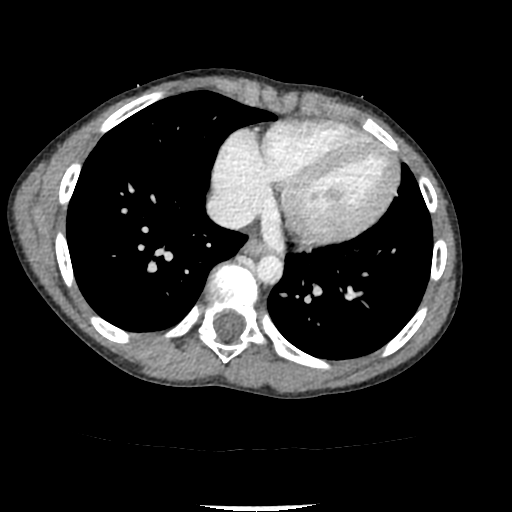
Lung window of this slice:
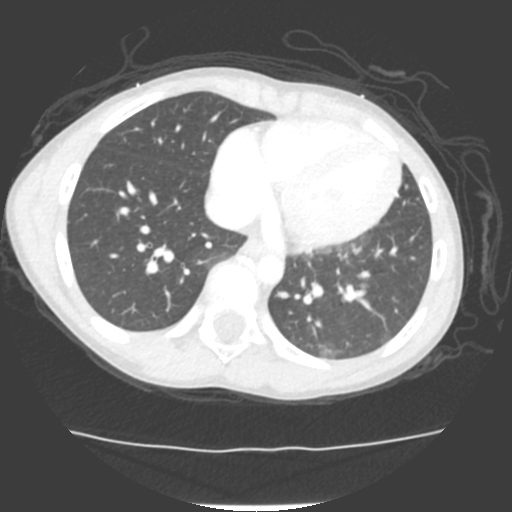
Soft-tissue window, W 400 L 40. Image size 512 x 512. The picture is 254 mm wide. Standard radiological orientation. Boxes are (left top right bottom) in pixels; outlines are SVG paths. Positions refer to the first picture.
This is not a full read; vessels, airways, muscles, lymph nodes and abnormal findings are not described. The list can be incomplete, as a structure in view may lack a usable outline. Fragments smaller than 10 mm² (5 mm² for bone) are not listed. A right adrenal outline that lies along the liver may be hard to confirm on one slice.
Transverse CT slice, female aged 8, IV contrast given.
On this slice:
Vertebral canal: outline M222 310L239 312L245 318L244 329L241 334L235 339H224L220 337L214 329L212 319L217 312Z
Right lung: outline M201 90L273 115L272 119L248 123L231 131L217 148L209 170V183L203 200L205 214L220 228L238 232L246 239L232 255L212 265L195 302L176 323L151 331H131L105 319L80 290L66 233L68 207L86 159L105 134L165 98Z with a hole M164 244L174 258L170 262L157 258L158 270L147 274L145 265L151 254Z
Left lung: outline M404 166L417 183L431 223L429 276L417 307L390 339L368 353L343 359L307 353L280 332L268 310V297L284 275L287 256L302 253L310 256L314 250L349 242L377 224L398 196Z with a hole M313 281L324 292L310 304H305L303 296L311 289Z with a hole M349 283L365 292L362 298L370 305L369 310L356 300L348 302L343 298L337 287L344 288Z
Heart: outline M288 116L352 123L398 157L399 182L393 197L383 213L357 235L304 249L277 252L260 239L225 227L208 215L206 204L212 168L225 140L241 128Z
Esophagus: (241 240 265 260)
Bone: outline M58 234L62 235L67 245L72 270V280L70 285H68L65 282L57 260L55 242Z; outline M73 164L79 165V172L70 197L67 201L62 203L59 199V187L66 170Z; outline M93 317L100 318L122 330L128 335L127 341L124 343H119L104 337L94 327L91 322V319Z; outline M153 93H159L160 96L109 129L105 131L101 130L102 124L115 111L131 101Z; (166 307 198 336); outline M230 265L245 268L255 280L256 296L252 308L256 314V325L263 340L259 343L249 341L239 353L223 362L202 340L198 330L202 326L206 311L216 301L221 303L224 300L219 291L221 289L216 286L214 280L217 272L223 266Z with a hole M225 307L235 309L246 319V327L240 336L241 344L225 346L214 341L216 335L212 325L213 315Z; outline M266 315L277 331L290 344L302 352L324 362L328 366L326 368L312 367L295 362L280 355L276 351L274 342L266 333L263 327L262 320Z; outline M368 119L374 122L392 138L396 144V149H391L363 127Z; outline M423 308H425L426 311L425 316L415 332L404 344L395 351L387 355H384L383 354L387 345Z; (420 177 437 211); outline M439 240L443 241L446 245V263L442 274L437 279H434L431 275L432 258L434 246Z
Body surface (skin): outline M215 68L324 86L358 96L393 119L419 146L439 175L453 205L459 230V297L439 339L421 358L397 375L352 391L303 398L271 397L223 387L153 383L123 371L88 346L53 311L24 271L10 236L6 211L17 179L34 157L61 132L114 96L173 74Z